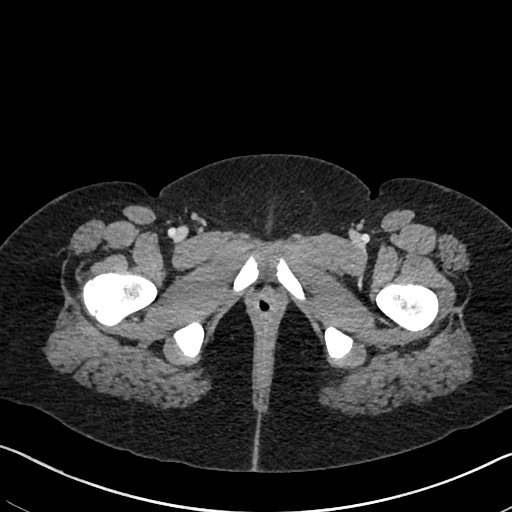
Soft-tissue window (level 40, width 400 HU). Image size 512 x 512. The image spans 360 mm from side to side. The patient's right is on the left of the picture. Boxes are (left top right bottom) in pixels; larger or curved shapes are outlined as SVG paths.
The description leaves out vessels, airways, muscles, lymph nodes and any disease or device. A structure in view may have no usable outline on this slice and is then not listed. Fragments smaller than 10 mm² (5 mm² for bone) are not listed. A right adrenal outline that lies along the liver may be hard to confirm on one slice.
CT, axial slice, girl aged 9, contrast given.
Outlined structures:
The right proximal femur is at outline M103 273L143 277L154 284L156 288L155 299L149 305L130 313L118 323L110 326L105 325L94 318L83 300V289L86 283Z. Rectum: (254 294 274 320). Left proximal femur: (375 284 438 331). The other bones are at (174 322 203 357); outline M251 257L256 263V268L258 271L257 277L247 286L237 291L234 288V281L241 269Z; outline M281 259L285 262L289 270L300 284L303 293V299L296 297L278 279L277 266Z; (324 327 352 358). The skin surface is at outline M254 154H293L325 160L352 173L370 188L397 178L434 182L472 198L510 224L511 410L475 427L452 433L433 445L397 457L329 471L261 475L202 471L178 463L143 459L86 439L37 409L0 400L1 241L41 207L77 188L122 181L157 192L208 164Z.